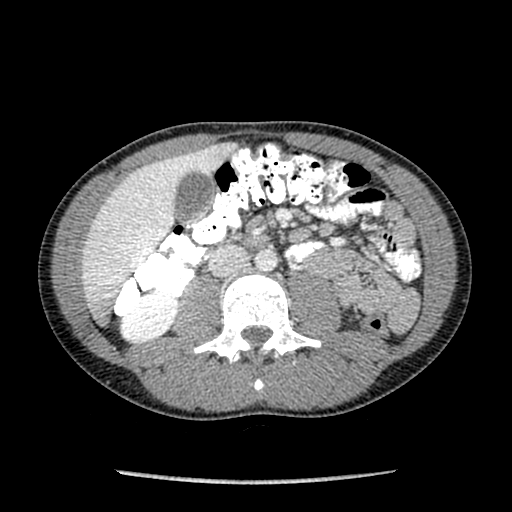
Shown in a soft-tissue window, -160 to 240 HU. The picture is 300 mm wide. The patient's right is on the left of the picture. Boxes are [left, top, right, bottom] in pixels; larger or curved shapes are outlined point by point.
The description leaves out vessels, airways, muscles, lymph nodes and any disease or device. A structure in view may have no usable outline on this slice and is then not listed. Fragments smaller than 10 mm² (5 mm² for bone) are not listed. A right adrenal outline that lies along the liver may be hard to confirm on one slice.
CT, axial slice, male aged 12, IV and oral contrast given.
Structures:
[{"structure": "liver", "location": ["outline 227,142 233,142 235,150 214,170 208,172 200,167 191,167 180,174 173,193 168,230 124,279 106,321 103,325 98,323 84,294 81,259 90,226 107,197 125,177 146,164"]},
{"structure": "large intestine", "location": ["outline 267,140 275,141 285,152 295,148 315,154 324,162 337,158 358,164 370,170 375,181 352,189 334,203 306,201 292,204 285,200 267,203 247,212 241,226 230,231 206,254 180,297 165,290 148,291 137,296 121,315 116,314 114,307 121,290 173,226 177,223 192,225 207,215 216,196 215,170 240,149 248,147 254,151", "[360, 314, 389, 338]"]},
{"structure": "right kidney", "location": ["[120, 292, 178, 342]"]},
{"structure": "gallbladder", "location": ["[174, 171, 213, 223]"]},
{"structure": "duodenum", "location": ["[242, 234, 272, 249]"]},
{"structure": "small intestine", "location": ["outline 367,186 381,187 390,200 399,202 417,233 414,246 421,257 421,272 408,285 418,293 420,306 412,324 403,334 392,331 386,315 380,310 355,312 346,308 330,280 294,266 285,256 286,248 292,244 318,240 352,250 385,268 385,261 362,233 356,220 336,223 312,215 304,208 307,204 335,205 350,193"]},
{"structure": "bones", "location": ["outline 244,276 276,282 288,301 287,316 291,328 302,336 317,340 319,345 303,345 283,353 274,348 266,349 264,345 271,337 272,330 265,325 252,324 240,332 248,347 239,350 235,359 213,350 196,352 197,347 213,340 222,332 223,294 233,282", "[255, 381, 262, 388]"]},
{"structure": "skin surface", "location": ["outline 271,120 320,122 353,130 403,155 437,184 455,209 469,245 471,286 459,326 441,352 409,381 368,405 338,415 252,415 192,421 155,413 127,401 92,378 71,358 56,338 44,313 38,285 38,259 42,238 54,210 72,185 92,166 146,134 192,122"]}]